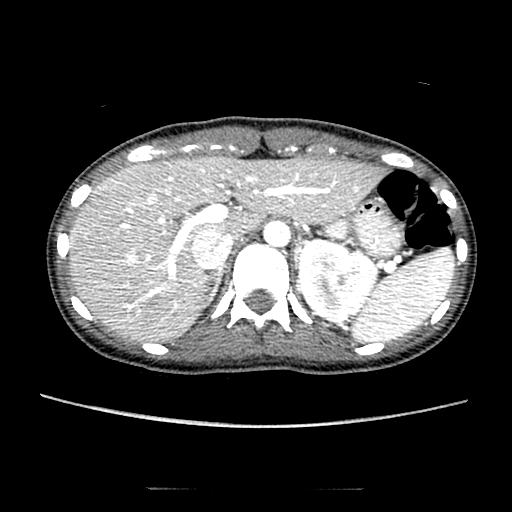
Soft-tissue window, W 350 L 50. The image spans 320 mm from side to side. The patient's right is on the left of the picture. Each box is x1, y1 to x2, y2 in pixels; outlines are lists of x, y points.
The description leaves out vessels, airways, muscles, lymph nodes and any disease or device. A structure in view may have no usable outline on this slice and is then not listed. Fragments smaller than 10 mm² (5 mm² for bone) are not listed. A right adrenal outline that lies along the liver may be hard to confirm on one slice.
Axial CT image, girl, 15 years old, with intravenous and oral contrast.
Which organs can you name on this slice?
Spinal canal, liver, spleen, stomach, large intestine and left kidney.
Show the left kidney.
Outline [311, 239, 323, 239, 343, 246, 370, 261, 379, 272, 378, 280, 364, 305, 348, 323, 338, 324, 320, 316, 310, 307, 302, 293, 299, 257, 304, 244].
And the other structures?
Spinal canal: x1=246 y1=288 x2=275 y2=313
Liver: outline [191, 156, 252, 160, 340, 157, 382, 164, 389, 169, 345, 215, 332, 221, 313, 223, 268, 213, 262, 223, 244, 235, 236, 235, 220, 225, 202, 227, 194, 234, 190, 250, 195, 264, 208, 276, 207, 290, 191, 325, 177, 337, 166, 341, 133, 342, 123, 339, 102, 327, 76, 292, 69, 267, 74, 222, 91, 190, 110, 174, 136, 164]
Spleen: outline [441, 248, 453, 251, 454, 271, 445, 296, 432, 314, 416, 328, 397, 338, 367, 343, 354, 340, 351, 336, 352, 325, 378, 284, 414, 258]
Stomach: outline [365, 199, 373, 199, 382, 204, 399, 225, 402, 233, 402, 244, 389, 257, 374, 259, 351, 243, 325, 237, 318, 233, 320, 225, 330, 224, 345, 218]
Large intestine: outline [395, 167, 414, 172, 434, 188, 449, 215, 453, 231, 451, 241, 421, 249, 414, 249, 407, 245, 402, 222, 374, 191]
Bones: x1=57 y1=234 x2=68 y2=256; x1=71 y1=297 x2=91 y2=319; x1=72 y1=185 x2=89 y2=205; x1=128 y1=146 x2=158 y2=161; x1=143 y1=343 x2=166 y2=354; x1=184 y1=145 x2=194 y2=151; x1=212 y1=145 x2=219 y2=148; outline [251, 244, 268, 246, 284, 257, 287, 264, 289, 291, 309, 317, 309, 323, 302, 320, 290, 306, 288, 330, 275, 319, 267, 319, 258, 326, 252, 319, 242, 317, 231, 324, 231, 303, 220, 315, 216, 317, 212, 315, 230, 287, 240, 252] with a hole [260, 287, 271, 292, 276, 300, 271, 309, 262, 315, 253, 312, 243, 301, 250, 291]; x1=357 y1=343 x2=382 y2=354; x1=383 y1=154 x2=412 y2=167; x1=431 y1=301 x2=449 y2=322; x1=440 y1=190 x2=455 y2=207; x1=456 y1=239 x2=467 y2=261
Skin surface: outline [225, 116, 307, 118, 364, 130, 411, 148, 453, 183, 471, 218, 477, 262, 467, 304, 454, 326, 437, 344, 404, 363, 363, 373, 313, 375, 277, 370, 179, 375, 112, 361, 95, 352, 76, 335, 58, 309, 46, 264, 50, 223, 67, 189, 96, 159, 126, 140, 169, 124]